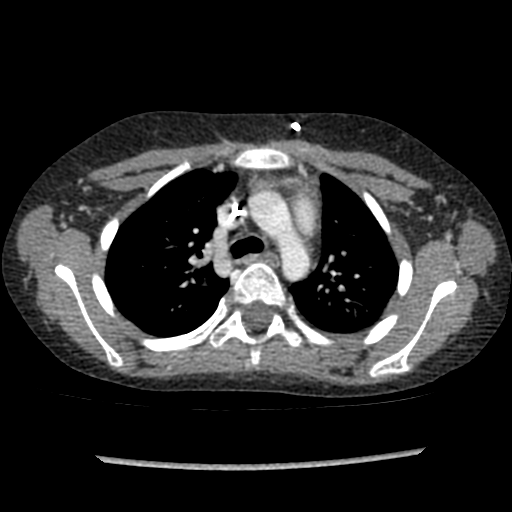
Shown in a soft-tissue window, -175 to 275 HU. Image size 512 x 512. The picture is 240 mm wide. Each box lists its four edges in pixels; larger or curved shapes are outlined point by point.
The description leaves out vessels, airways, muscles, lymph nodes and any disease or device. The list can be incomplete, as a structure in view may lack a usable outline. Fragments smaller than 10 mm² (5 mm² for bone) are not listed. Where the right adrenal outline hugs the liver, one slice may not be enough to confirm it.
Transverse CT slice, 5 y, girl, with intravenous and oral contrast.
On this slice:
Spinal canal: left=242, top=301, right=270, bottom=330. The right lung is at outline (195, 170) (232, 174) (235, 181) (214, 206) (215, 224) (201, 239) (202, 245) (189, 254) (182, 272) (186, 276) (177, 287) (182, 290) (190, 285) (209, 288) (205, 276) (200, 280) (196, 278) (196, 272) (209, 267) (216, 277) (227, 282) (227, 288) (212, 313) (192, 329) (171, 335) (151, 333) (120, 310) (106, 284) (110, 248) (120, 227) (135, 212) (170, 183) with a hole (165, 235) (178, 245) (177, 249) (161, 248) (166, 243). The left lung is at outline (323, 175) (341, 183) (361, 201) (383, 232) (397, 266) (393, 290) (369, 323) (363, 325) (358, 320) (356, 306) (364, 305) (360, 301) (347, 296) (342, 298) (343, 309) (351, 314) (355, 323) (350, 331) (324, 328) (311, 321) (298, 307) (291, 291) (295, 284) (303, 282) (318, 269) (325, 277) (325, 281) (315, 287) (318, 299) (321, 293) (329, 295) (332, 290) (346, 291) (344, 273) (335, 267) (336, 254) (331, 251) (324, 254). Esophagus: left=242, top=252, right=278, bottom=266. The right breast is at outline (167, 112) (197, 116) (207, 122) (207, 130) (200, 137) (190, 141) (138, 149) (95, 167) (81, 167) (73, 162) (78, 149) (84, 143) (118, 122) (133, 116). Left breast: outline (340, 113) (370, 118) (407, 134) (417, 140) (426, 150) (428, 155) (426, 163) (424, 165) (400, 161) (331, 140) (316, 130) (313, 123) (318, 116). Skeleton at outline (60, 264) (71, 270) (81, 301) (84, 305) (89, 319) (101, 338) (120, 357) (120, 365) (114, 365) (109, 361) (106, 351) (85, 320) (78, 304) (78, 300) (72, 289) (55, 272) (56, 266); left=92, top=276, right=112, bottom=314; left=100, top=220, right=118, bottom=249; outline (222, 298) (224, 299) (226, 311) (224, 316) (213, 328) (215, 330) (217, 329) (235, 312) (238, 312) (246, 335) (253, 341) (243, 341) (238, 337) (232, 336) (225, 340) (221, 345) (215, 347) (210, 342) (210, 336) (208, 335) (199, 343) (189, 345) (184, 349) (179, 350) (156, 351) (146, 345) (145, 343) (148, 340) (180, 336) (195, 330) (213, 315); outline (185, 162) (189, 164) (188, 168) (168, 180) (152, 194) (148, 194) (150, 188) (159, 179); left=234, top=264, right=284, bottom=305; left=235, top=149, right=288, bottom=168; left=251, top=351, right=259, bottom=364; left=267, top=316, right=283, bottom=335; left=285, top=332, right=301, bottom=346; outline (291, 306) (293, 307) (293, 313) (296, 317) (304, 325) (322, 336) (325, 339) (325, 342) (315, 343) (311, 342) (308, 339) (290, 315) (288, 310); left=364, top=194, right=389, bottom=231; left=365, top=315, right=396, bottom=344; outline (447, 281) (455, 282) (456, 288) (453, 293) (449, 293) (442, 297) (434, 306) (418, 339) (406, 356) (406, 365) (408, 368) (400, 372) (387, 372) (372, 376) (370, 374) (370, 371) (375, 364) (397, 353) (410, 342) (426, 317) (434, 290) (439, 284); left=398, top=261, right=412, bottom=294. The outer skin contour is at outline (160, 110) (352, 113) (388, 122) (424, 143) (478, 188) (510, 239) (510, 301) (491, 338) (470, 361) (430, 383) (388, 395) (347, 399) (247, 391) (147, 391) (91, 377) (62, 362) (33, 333) (1, 285) (1, 239) (28, 189) (54, 161) (114, 122).